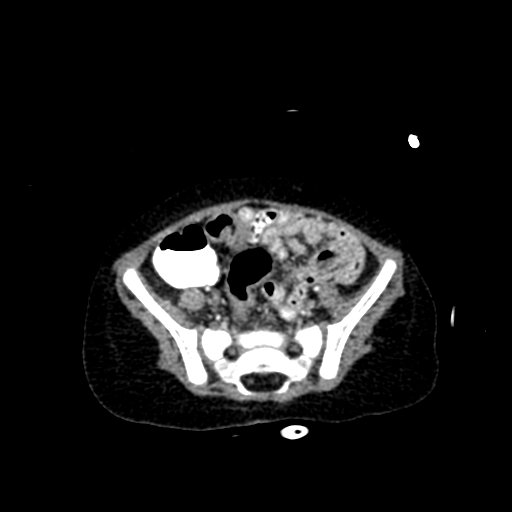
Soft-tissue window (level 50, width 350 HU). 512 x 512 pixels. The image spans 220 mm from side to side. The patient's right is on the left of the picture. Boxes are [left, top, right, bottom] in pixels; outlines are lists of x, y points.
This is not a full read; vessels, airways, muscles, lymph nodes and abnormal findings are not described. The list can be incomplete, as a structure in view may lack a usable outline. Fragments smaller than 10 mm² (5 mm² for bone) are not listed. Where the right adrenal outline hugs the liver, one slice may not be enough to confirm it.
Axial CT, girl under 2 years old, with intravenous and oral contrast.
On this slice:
| Organ or tissue | Where |
|---|---|
| Small intestine | outline 244,206 287,208 335,222 364,245 366,261 363,270 349,287 334,282 314,283 297,319 282,320 260,293 261,286 276,271 275,254 261,242 241,243 238,237 236,210 |
| Large intestine | outline 221,211 235,216 236,238 241,245 260,244 274,257 274,269 258,287 257,306 244,325 238,325 231,312 224,283 226,257 230,250 223,244 214,242 212,245 220,263 220,278 213,286 173,287 152,265 154,247 162,237 187,224 205,222 |
| Bones | outline 129,269 134,270 153,300 176,323 183,328 196,331 195,348 206,374 206,378 202,383 196,384 189,379 182,354 174,337 124,282 124,274; outline 313,326 317,326 321,333 321,345 305,375 293,380 287,374 273,370 254,370 243,373 238,377 238,381 249,392 248,394 242,393 235,383 226,381 222,377 215,366 216,362 206,355 202,346 205,330 226,332 230,343 222,350 221,356 227,363 234,363 252,349 244,347 239,342 240,335 259,331 273,332 282,338 275,349 288,359 297,360 304,354 304,348 296,339 296,335 300,330; outline 387,260 391,260 395,264 395,268 390,278 376,299 351,329 341,351 335,375 331,378 323,377 320,374 320,368 326,350 328,335 327,327 341,321 351,311 375,281 |
| Skin surface | outline 256,175 301,178 331,188 382,220 401,239 423,276 437,311 438,373 433,387 421,400 403,409 345,422 265,423 230,429 182,430 123,419 106,409 96,398 84,371 82,336 90,287 108,246 138,216 183,188 217,178 |